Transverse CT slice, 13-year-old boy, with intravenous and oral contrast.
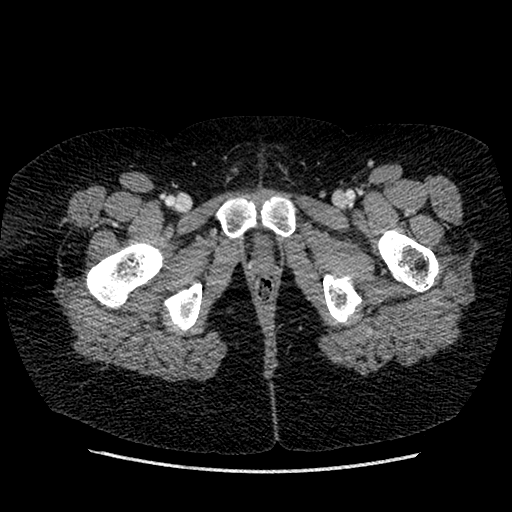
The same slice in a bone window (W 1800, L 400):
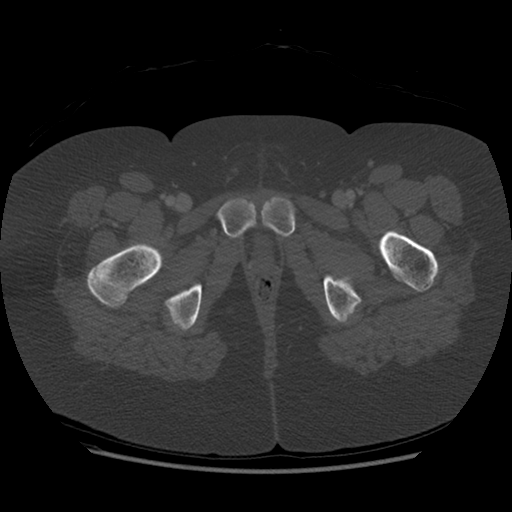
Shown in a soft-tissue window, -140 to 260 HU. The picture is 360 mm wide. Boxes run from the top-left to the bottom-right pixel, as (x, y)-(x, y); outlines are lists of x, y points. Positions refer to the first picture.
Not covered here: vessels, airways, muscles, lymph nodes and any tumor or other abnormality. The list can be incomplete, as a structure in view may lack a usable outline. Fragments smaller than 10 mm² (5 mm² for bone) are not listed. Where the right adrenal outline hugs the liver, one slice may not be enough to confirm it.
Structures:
[{"structure": "bladder", "location": ["(253, 232)-(274, 260)"]},
{"structure": "rectum", "location": ["(254, 274)-(274, 303)"]},
{"structure": "prostate gland", "location": ["(249, 260)-(275, 273)"]},
{"structure": "upper right femur", "location": ["outline (135, 245) (146, 245) (154, 248) (161, 257) (159, 269) (150, 278) (130, 290) (122, 304) (109, 306) (92, 293) (87, 283) (87, 276) (98, 263)"]},
{"structure": "upper left femur", "location": ["(379, 231)-(437, 291)"]},
{"structure": "remaining bones", "location": ["(165, 283)-(202, 330)", "(216, 198)-(255, 237)", "(261, 197)-(295, 236)", "(323, 275)-(361, 321)"]},
{"structure": "body surface (skin)", "location": ["outline (228, 116) (297, 116) (329, 122) (349, 131) (373, 124) (430, 124) (463, 132) (486, 148) (510, 217) (510, 294) (487, 363) (470, 394) (451, 418) (421, 433) (375, 445) (317, 453) (276, 448) (254, 455) (226, 457) (166, 451) (131, 443) (71, 419) (48, 404) (20, 354) (1, 294) (1, 217) (15, 175) (47, 149) (79, 134) (108, 128) (141, 127) (172, 136) (195, 123)"]}]